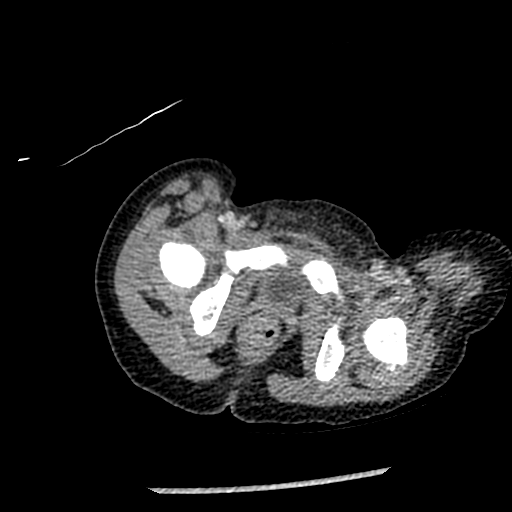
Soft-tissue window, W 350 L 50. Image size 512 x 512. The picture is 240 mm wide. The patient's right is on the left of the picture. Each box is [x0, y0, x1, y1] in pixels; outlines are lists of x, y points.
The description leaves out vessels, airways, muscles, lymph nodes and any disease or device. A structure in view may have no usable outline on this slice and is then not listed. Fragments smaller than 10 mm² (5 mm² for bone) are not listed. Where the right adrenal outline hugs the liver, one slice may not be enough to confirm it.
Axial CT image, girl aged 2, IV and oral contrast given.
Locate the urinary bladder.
At [264, 271, 301, 303].
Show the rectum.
At [237, 313, 281, 357].
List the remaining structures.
- Right proximal femur: [159, 240, 206, 289]
- Left proximal femur: [362, 316, 407, 367]
- Other bones: outline 225,272 233,278 230,284 229,292 213,329 207,334 200,335 195,332 190,306 194,299 201,292 213,287; [225, 245, 286, 273]; [303, 260, 336, 293]; [315, 327, 343, 381]
- Skin surface: outline 190,158 208,158 227,167 236,187 232,200 239,207 270,199 330,202 360,218 380,243 390,250 399,250 425,234 441,230 468,228 489,233 510,245 510,290 492,320 471,340 450,378 435,391 393,411 339,426 264,425 229,415 199,415 185,411 138,386 118,363 98,307 95,267 106,230 127,196 156,171